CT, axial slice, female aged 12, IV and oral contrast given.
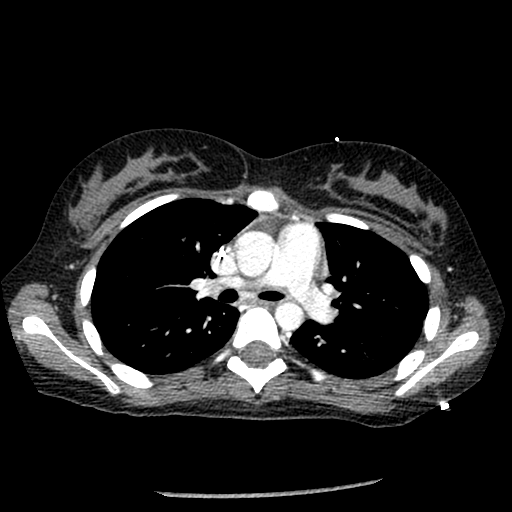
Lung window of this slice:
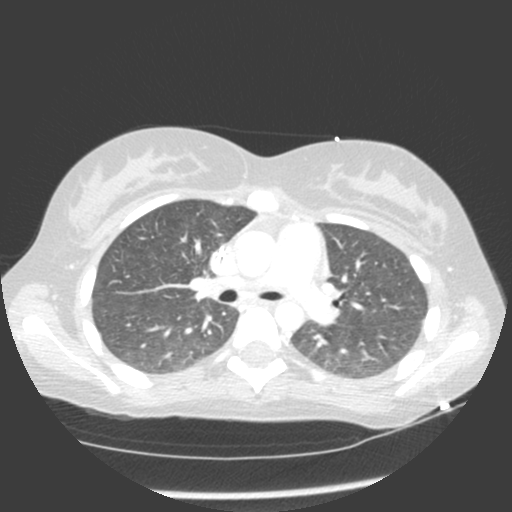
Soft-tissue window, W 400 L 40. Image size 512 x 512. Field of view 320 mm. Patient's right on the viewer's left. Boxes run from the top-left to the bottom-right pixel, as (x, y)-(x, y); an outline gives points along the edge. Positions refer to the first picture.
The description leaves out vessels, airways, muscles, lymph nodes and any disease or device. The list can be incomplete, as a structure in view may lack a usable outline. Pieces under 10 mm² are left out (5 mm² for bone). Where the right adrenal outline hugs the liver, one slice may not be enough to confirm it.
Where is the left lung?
Outline (325, 223) (365, 230) (388, 242) (405, 255) (425, 289) (427, 310) (413, 344) (395, 363) (372, 375) (352, 377) (335, 373) (314, 362) (292, 342) (294, 333) (305, 323) (310, 321) (319, 326) (329, 326) (340, 315) (336, 303) (343, 290) (329, 280) (332, 273) (326, 240) (320, 228) with a hole (352, 301) (359, 303) (363, 309) (354, 308) (351, 305) with a hole (316, 333) (327, 342) (319, 348) (315, 347) (316, 341) (312, 337); 49.1 cm².
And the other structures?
- Spinal canal: outline (253, 340) (263, 340) (269, 344) (273, 350) (273, 357) (263, 368) (251, 368) (246, 364) (242, 358) (241, 351) (243, 347)
- Right lung: outline (191, 199) (210, 200) (222, 206) (243, 206) (255, 215) (211, 253) (200, 275) (188, 283) (165, 283) (160, 287) (188, 288) (194, 292) (193, 297) (198, 302) (205, 298) (218, 302) (224, 291) (232, 290) (236, 297) (224, 303) (237, 311) (237, 320) (224, 343) (208, 355) (172, 371) (144, 371) (117, 357) (104, 343) (94, 322) (92, 292) (98, 265) (115, 238) (133, 222) (166, 204) with a hole (196, 239) (202, 249) (199, 254) (194, 247) with a hole (206, 314) (212, 320) (203, 331) (201, 325); 71.9 cm²
- Thymus: outline (271, 216) (288, 216) (291, 219) (284, 224) (277, 232) (269, 232) (253, 227) (259, 221); 1.7 cm²
- Esophagus: (246, 299)-(264, 306)
- Right breast: outline (153, 145) (194, 152) (204, 160) (208, 171) (199, 176) (153, 183) (128, 193) (111, 204) (102, 220) (89, 233) (82, 237) (76, 236) (68, 223) (66, 207) (81, 177) (96, 166) (111, 175) (129, 156); 21.1 cm²
- Left breast: outline (340, 160) (376, 161) (397, 166) (409, 173) (443, 207) (448, 221) (445, 244) (432, 247) (377, 210) (327, 195) (320, 185) (322, 175) (330, 165); 23.5 cm²
- Bones: outline (32, 315) (41, 319) (56, 339) (66, 349) (93, 368) (104, 374) (117, 386) (119, 390) (115, 393) (110, 391) (96, 374) (74, 361) (52, 339) (46, 335) (38, 333) (27, 333) (22, 326) (22, 322) (24, 318); outline (93, 268) (95, 270) (93, 285) (89, 298) (86, 304) (83, 305) (81, 303) (80, 298) (81, 283) (87, 272); outline (84, 321) (88, 321) (91, 323) (98, 334) (102, 352) (100, 354) (96, 353) (93, 350) (86, 338) (83, 331); outline (114, 364) (122, 364) (137, 370) (147, 378) (151, 385) (146, 388) (137, 388) (126, 383) (120, 379) (113, 371) (112, 366); outline (166, 195) (175, 195) (176, 197) (150, 209) (128, 224) (122, 227) (121, 226) (125, 218) (135, 209) (151, 200); outline (233, 356) (237, 356) (249, 368) (251, 367) (264, 369) (277, 358) (280, 358) (286, 367) (283, 371) (270, 378) (261, 387) (260, 390) (256, 392) (247, 380) (232, 371) (227, 366) (229, 359); outline (253, 307) (260, 307) (265, 309) (272, 317) (272, 321) (280, 338) (280, 345) (278, 348) (275, 349) (266, 342) (257, 339) (248, 342) (240, 348) (236, 347) (233, 344) (241, 317); outline (256, 191) (269, 192) (273, 196) (277, 206) (274, 209) (268, 211) (258, 210) (249, 205) (248, 198) (252, 193); (314, 372)-(322, 379); outline (331, 214) (339, 214) (355, 218) (364, 223) (367, 227) (362, 228) (348, 223) (331, 221) (328, 218) (328, 216); outline (419, 350) (421, 350) (424, 353) (421, 362) (411, 373) (401, 379) (396, 379) (395, 378) (398, 374) (398, 368) (401, 361) (409, 354); outline (469, 331) (474, 331) (478, 335) (476, 343) (471, 348) (457, 351) (449, 355) (437, 363) (403, 393) (399, 395) (396, 393) (420, 369) (437, 359) (458, 336); outline (413, 255) (419, 257) (427, 266) (430, 273) (430, 280) (428, 282) (423, 281) (419, 277) (412, 265) (410, 257); outline (435, 307) (439, 310) (439, 323) (435, 335) (429, 340) (426, 337) (424, 325) (429, 310)
- Skin surface: outline (156, 128) (180, 128) (210, 134) (262, 157) (277, 156) (333, 140) (356, 140) (394, 146) (419, 160) (439, 178) (459, 204) (501, 299) (503, 316) (499, 332) (478, 379) (447, 404) (398, 427) (371, 427) (341, 419) (259, 421) (186, 415) (141, 417) (87, 407) (43, 392) (32, 379) (17, 347) (1, 297) (1, 280) (29, 251) (56, 191) (83, 159) (116, 138)